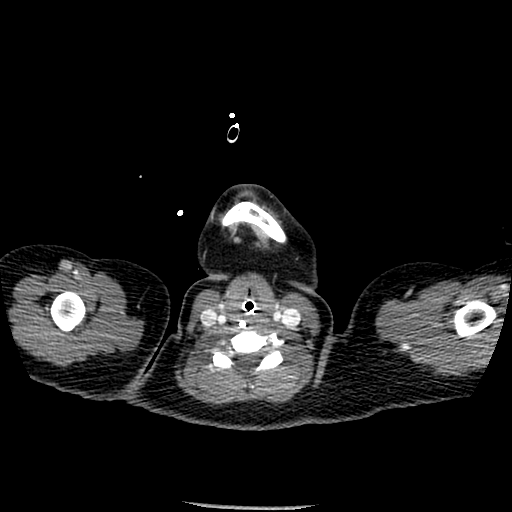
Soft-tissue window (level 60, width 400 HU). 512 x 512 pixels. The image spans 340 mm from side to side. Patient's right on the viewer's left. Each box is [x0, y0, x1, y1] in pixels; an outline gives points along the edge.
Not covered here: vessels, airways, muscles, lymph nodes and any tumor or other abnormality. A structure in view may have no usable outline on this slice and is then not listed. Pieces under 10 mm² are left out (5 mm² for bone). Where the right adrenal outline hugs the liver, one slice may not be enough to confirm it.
Axial CT image, 10 y, female, with intravenous contrast.
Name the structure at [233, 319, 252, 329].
Esophagus.
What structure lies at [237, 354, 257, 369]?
Spinal canal.
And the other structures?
Bones: [51, 292, 85, 331]; [209, 351, 231, 367]; outline 244,201 251,202 268,213 275,220 283,232 283,240 278,241 270,237 263,233 259,227 246,221 238,221 228,225 224,224 222,221 227,212 236,204; [231, 331, 283, 353]; [258, 351, 282, 370]; [454, 301, 495, 336]
Skin surface: outline 241,184 261,186 271,192 306,230 315,247 319,291 339,325 347,321 366,286 396,266 436,262 474,268 510,257 510,298 491,355 472,390 462,397 389,409 349,421 271,430 237,430 182,421 122,401 81,397 41,383 30,374 14,339 1,296 1,255 27,245 51,244 97,258 125,260 156,275 177,302 200,275 198,241 214,204 226,190